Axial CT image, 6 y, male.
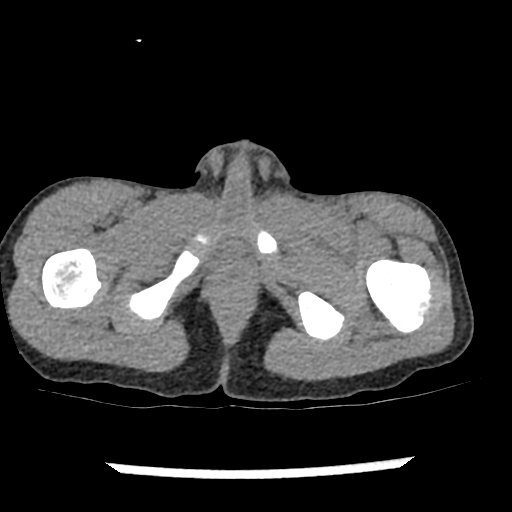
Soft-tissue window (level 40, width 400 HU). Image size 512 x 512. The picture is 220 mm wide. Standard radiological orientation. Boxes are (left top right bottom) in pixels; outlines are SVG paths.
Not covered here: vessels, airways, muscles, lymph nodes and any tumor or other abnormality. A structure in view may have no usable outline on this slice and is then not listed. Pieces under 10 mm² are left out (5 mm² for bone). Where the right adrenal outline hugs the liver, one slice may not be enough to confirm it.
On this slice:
Rectum: outline M229 283H235L240 285L245 293V304L239 309H225L219 304L217 300V288L223 284Z; 1.3 cm²
Gonads (testes): (206 150 224 170); (257 155 271 174)
Right proximal femur: outline M77 248H86L92 255L96 266V276L101 282V286L88 305L74 308L54 307L44 295L41 278L42 269L50 256Z; 5.4 cm²
Left proximal femur: outline M379 259L415 263L427 272L431 288L430 306L422 325L409 333L399 331L370 297L366 286V272L370 264Z; 6.8 cm²
Other bones: outline M185 251H188L195 256L198 259V262L191 272L176 285L163 311L157 317L151 319H146L138 315L129 305L131 297L134 294L166 279L173 272L176 262Z; (198 236 205 242); (257 231 276 252); outline M307 291L328 303L343 316L341 327L338 332L331 337L322 339L314 337L306 331L299 310L298 297L302 292Z
Skin surface: outline M238 140L256 143L271 152L289 174L291 185L301 192L335 195L373 190L401 194L424 204L445 227L461 266L473 316V327L465 348L454 359L388 389L341 399L291 403L246 401L218 393L162 397L112 385L60 383L44 377L30 365L18 347L1 306L4 302L0 272L1 230L39 192L62 180L101 176L155 186H179L191 178L211 150Z